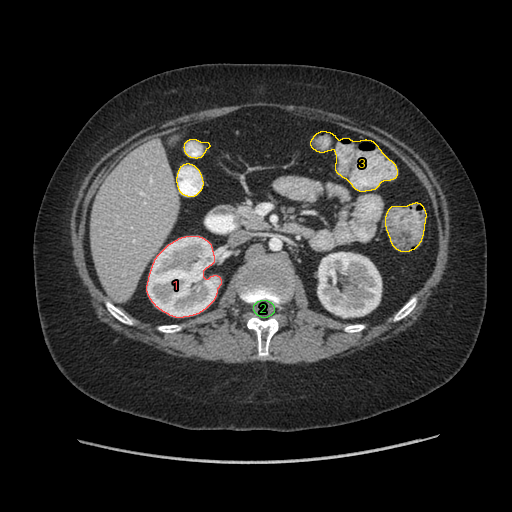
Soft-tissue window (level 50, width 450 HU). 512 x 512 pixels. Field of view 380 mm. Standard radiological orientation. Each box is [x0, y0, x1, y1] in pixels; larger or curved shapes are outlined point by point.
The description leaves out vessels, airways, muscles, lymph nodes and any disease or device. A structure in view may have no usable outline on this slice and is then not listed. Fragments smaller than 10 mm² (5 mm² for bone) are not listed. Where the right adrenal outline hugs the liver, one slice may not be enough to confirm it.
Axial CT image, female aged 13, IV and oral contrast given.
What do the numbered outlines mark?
1: right kidney
2: spinal canal
3: large intestine
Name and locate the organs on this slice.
Spinal canal: [253, 300, 274, 317]. The liver is at outline 153,137 159,138 165,151 179,196 179,210 167,237 145,267 131,298 117,303 102,285 92,257 92,209 98,190 111,171 134,148. Pancreas: [240, 206, 268, 230]. Duodenum: [204, 205, 240, 235]; outline 286,223 310,228 315,230 316,232 311,237 305,238 299,233 287,232 283,228 283,225. Small intestine: outline 280,176 298,176 339,184 354,198 361,194 378,194 384,205 374,236 367,242 356,240 339,244 324,252 315,250 310,242 320,230 332,229 338,218 336,209 332,205 294,200 278,193 272,187 272,182. Large intestine: [176, 163, 203, 196]; [183, 139, 210, 158]; outline 320,131 330,132 339,140 349,138 353,141 365,139 373,141 395,164 396,177 382,181 375,189 365,191 355,189 336,172 336,155 333,149 319,152 311,147 311,139; [385, 202, 426, 251]. The right kidney is at outline 185,236 199,236 211,244 214,262 203,271 203,276 207,279 217,275 221,279 221,284 214,300 205,309 193,315 175,317 155,306 147,294 146,285 156,256 168,244. Left kidney: outline 337,251 354,252 367,257 381,276 381,299 378,305 366,315 356,318 340,317 327,310 317,296 317,274 320,261 327,254. The skeleton is at outline 108,303 118,309 131,322 127,323 117,318 108,308; [159, 325, 179, 332]; [242, 290, 279, 302]; outline 253,317 256,317 262,321 266,321 273,318 278,323 277,330 269,340 266,355 260,355 258,349 257,332 253,328 249,328 247,326 248,321; [346, 325, 363, 331]; [395, 298, 415, 319]. The outer skin contour is at outline 202,64 297,64 365,76 404,96 447,142 477,197 487,253 487,289 481,326 466,361 447,382 403,407 335,427 292,433 280,430 200,431 174,427 109,407 82,392 61,372 44,339 34,279 34,233 48,184 76,136 109,100 151,76.